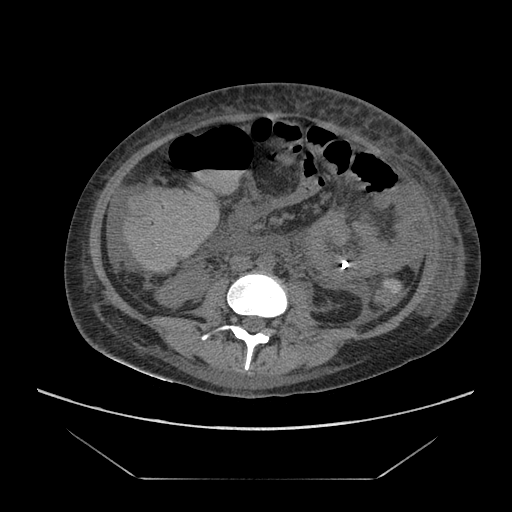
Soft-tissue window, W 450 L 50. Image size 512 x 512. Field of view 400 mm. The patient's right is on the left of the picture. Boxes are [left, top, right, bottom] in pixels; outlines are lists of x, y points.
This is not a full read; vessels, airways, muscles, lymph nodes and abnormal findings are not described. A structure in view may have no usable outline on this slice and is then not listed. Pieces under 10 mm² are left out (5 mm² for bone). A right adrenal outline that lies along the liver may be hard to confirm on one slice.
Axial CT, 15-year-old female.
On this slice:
Small intestine: outline 257,117 318,124 391,165 407,185 419,217 422,239 415,258 370,277 321,284 307,262 303,238 323,210 331,204 340,206 353,221 364,219 375,224 384,238 392,235 393,211 390,207 380,209 373,206 367,196 352,188 343,178 303,201 281,209 272,208 270,203 274,197 295,191 299,167 295,162 275,166 266,161 245,126; about 91.8 cm² on this slice
Large intestine: outline 221,124 236,124 244,130 254,146 255,161 235,190 219,196 220,218 210,235 170,270 152,275 136,261 122,237 122,220 128,198 138,184 171,189 184,186 189,176 168,163 167,142 179,134; [372, 277, 402, 308]; about 73.3 cm² on this slice
Right kidney: [156, 270, 210, 308]; about 9.3 cm² on this slice
Skeleton: [228, 274, 286, 317]; outline 231,326 239,327 250,335 260,333 267,337 267,340 264,343 258,343 254,346 251,353 249,366 247,368 245,367 246,356 248,352 246,343 234,334 230,328
Outer skin contour: outline 264,82 320,86 372,104 412,131 455,182 477,232 479,282 465,319 438,348 390,371 344,387 317,393 244,398 207,393 145,375 104,355 79,331 66,295 64,259 76,206 95,171 124,139 169,108 214,90